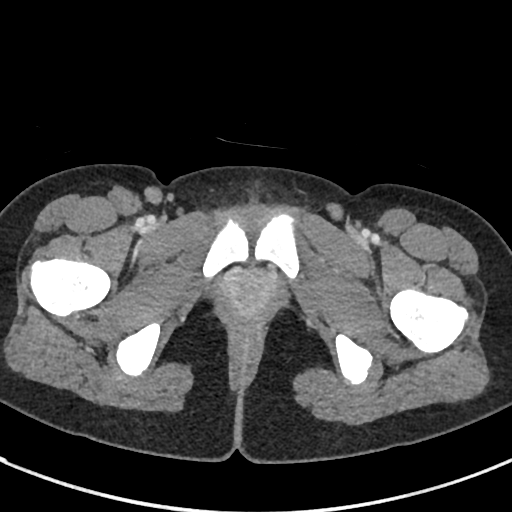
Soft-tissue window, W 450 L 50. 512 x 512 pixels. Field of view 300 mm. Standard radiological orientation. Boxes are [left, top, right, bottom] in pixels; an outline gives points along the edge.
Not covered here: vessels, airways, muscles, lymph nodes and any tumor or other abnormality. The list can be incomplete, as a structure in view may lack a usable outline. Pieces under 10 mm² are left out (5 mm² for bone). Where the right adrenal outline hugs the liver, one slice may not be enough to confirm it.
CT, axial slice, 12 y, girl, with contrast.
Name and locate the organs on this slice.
| Structure | Location |
|---|---|
| Right proximal femur | outline 55,259 72,260 101,268 110,281 105,296 93,306 72,310 64,316 46,310 36,300 30,287 31,267 37,260 |
| Left proximal femur | outline 408,289 451,300 466,310 465,325 447,347 435,352 423,351 395,325 390,315 391,300 398,292 |
| Other bones | [116, 323, 160, 375]; outline 230,219 243,230 247,240 248,255 244,260 232,261 212,276 207,277 203,273 203,265 208,252 218,234; [255, 214, 298, 278]; [335, 334, 372, 384] |
| Outer skin contour | outline 90,164 141,166 165,180 217,166 273,166 314,174 351,191 378,184 400,184 434,192 465,205 481,216 511,248 510,409 419,445 333,461 267,465 240,456 202,462 135,453 65,435 1,407 1,207 50,174 |